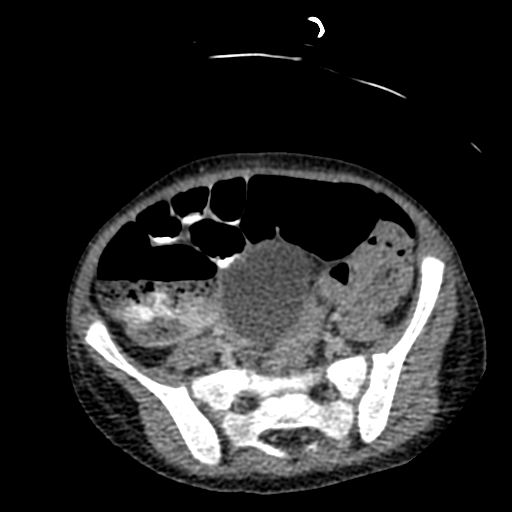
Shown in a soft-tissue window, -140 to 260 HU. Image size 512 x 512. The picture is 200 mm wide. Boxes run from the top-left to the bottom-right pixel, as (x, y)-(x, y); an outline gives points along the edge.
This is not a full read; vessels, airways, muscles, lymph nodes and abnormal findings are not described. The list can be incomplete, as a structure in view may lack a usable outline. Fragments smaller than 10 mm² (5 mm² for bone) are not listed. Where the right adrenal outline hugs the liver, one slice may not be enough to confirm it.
Axial CT image, 3-year-old girl, with intravenous and oral contrast.
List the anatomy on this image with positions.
Large intestine: outline (125, 222) (130, 222) (156, 246) (186, 246) (214, 266) (217, 273) (215, 317) (201, 335) (169, 346) (140, 345) (103, 313) (94, 290) (94, 268) (105, 242); outline (384, 226) (397, 231) (414, 249) (414, 277) (407, 296) (393, 310) (379, 315) (362, 314) (335, 304) (312, 346) (293, 362) (276, 363) (270, 351) (284, 345) (300, 327) (310, 305) (317, 271) (358, 254)
Small intestine: outline (258, 171) (331, 178) (383, 190) (409, 211) (417, 224) (418, 238) (413, 241) (393, 225) (383, 223) (364, 246) (340, 261) (322, 262) (289, 242) (268, 238) (247, 246) (227, 263) (215, 263) (185, 241) (156, 243) (134, 221) (143, 208) (176, 190) (215, 178)
Urinary bladder: outline (266, 243) (286, 244) (301, 252) (309, 265) (310, 280) (305, 306) (293, 329) (277, 341) (258, 344) (240, 338) (230, 329) (221, 310) (221, 290) (230, 265) (246, 251)
Bones: outline (97, 321) (105, 328) (117, 351) (135, 370) (158, 384) (172, 388) (183, 386) (186, 389) (197, 410) (214, 430) (219, 446) (219, 456) (216, 462) (206, 463) (195, 457) (162, 401) (136, 377) (108, 361) (86, 341) (88, 330); outline (228, 369) (245, 369) (248, 377) (253, 373) (270, 381) (302, 378) (308, 374) (311, 374) (312, 377) (307, 380) (308, 383) (303, 388) (282, 387) (265, 396) (255, 390) (242, 389) (233, 395) (233, 399) (226, 409) (215, 409) (208, 401) (195, 396) (192, 389) (195, 380); outline (287, 393) (303, 394) (322, 406) (337, 400) (346, 403) (352, 410) (351, 422) (345, 422) (349, 426) (347, 432) (341, 433) (341, 437) (337, 438) (318, 427) (308, 425) (269, 427) (262, 430) (257, 438) (263, 444) (283, 452) (282, 456) (267, 453) (254, 445) (236, 446) (232, 443) (223, 427) (228, 413) (234, 412) (244, 416) (257, 410) (267, 398) (280, 398); (328, 356)-(366, 398); outline (432, 258) (443, 264) (436, 299) (425, 323) (404, 357) (385, 425) (371, 441) (366, 441) (360, 432) (358, 407) (370, 386) (372, 356) (378, 353) (386, 354) (404, 335) (419, 299) (422, 284) (421, 269)
Skin surface: outline (248, 152) (321, 156) (351, 164) (376, 176) (420, 206) (445, 231) (461, 259) (483, 320) (483, 369) (471, 393) (451, 420) (418, 453) (394, 467) (341, 483) (291, 493) (228, 493) (200, 489) (163, 477) (119, 449) (98, 430) (76, 396) (66, 359) (64, 322) (70, 284) (85, 252) (125, 208) (173, 170) (210, 156)